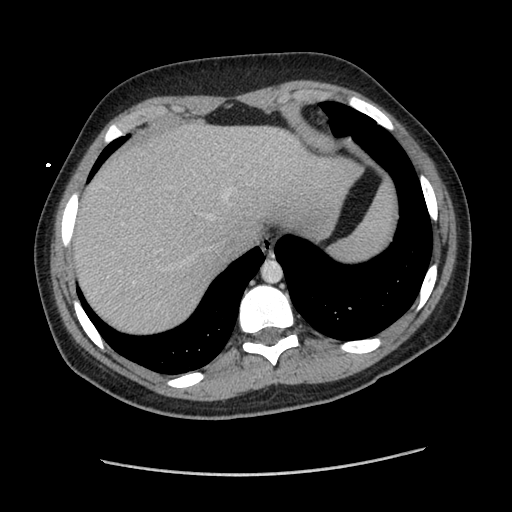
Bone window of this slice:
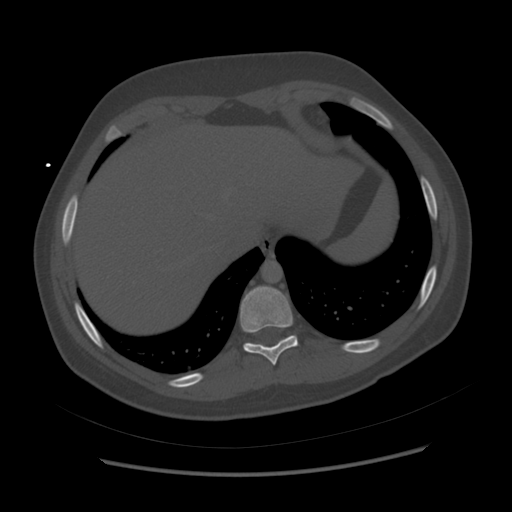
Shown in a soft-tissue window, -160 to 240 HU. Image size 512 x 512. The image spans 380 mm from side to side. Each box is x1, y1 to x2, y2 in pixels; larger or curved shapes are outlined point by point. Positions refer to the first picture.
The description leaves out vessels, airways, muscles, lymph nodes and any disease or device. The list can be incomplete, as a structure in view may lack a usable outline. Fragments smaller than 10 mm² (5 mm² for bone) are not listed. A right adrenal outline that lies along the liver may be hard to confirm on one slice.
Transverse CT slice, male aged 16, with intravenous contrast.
On this slice:
| Organ or tissue | Where |
|---|---|
| Liver | outline [176, 122, 202, 122, 218, 128, 279, 128, 292, 134, 311, 153, 352, 160, 361, 166, 361, 171, 349, 185, 335, 223, 325, 237, 312, 239, 289, 228, 273, 225, 213, 277, 182, 322, 158, 332, 131, 333, 105, 320, 86, 297, 74, 262, 75, 227, 84, 192, 99, 170, 143, 130] |
| Right lung | outline [253, 248, 259, 250, 259, 267, 241, 294, 233, 328, 220, 351, 195, 369, 188, 367, 179, 373, 162, 373, 125, 357, 102, 336, 84, 308, 86, 304, 102, 322, 120, 334, 154, 336, 168, 332, 186, 322, 210, 285]; outline [119, 138, 123, 138, 123, 142, 113, 150, 98, 167, 96, 167, 95, 164, 102, 151, 111, 142] |
| Spinal canal | outline [268, 327, 276, 329, 279, 334, 278, 340, 270, 345, 265, 344, 258, 339, 260, 333] |
| Esophagus | x1=261 y1=237 x2=272 y2=249 |
| Left lung | outline [323, 102, 336, 102, 368, 116, 402, 148, 419, 181, 431, 226, 431, 254, 415, 298, 386, 327, 360, 339, 331, 337, 302, 316, 292, 302, 284, 270, 274, 252, 281, 238, 294, 236, 338, 264, 358, 266, 386, 251, 398, 229, 400, 201, 394, 179, 351, 135, 332, 132, 330, 118, 321, 107] |
| Spleen | outline [386, 179, 389, 179, 391, 182, 396, 201, 396, 220, 386, 241, 373, 255, 362, 260, 350, 261, 333, 255, 330, 249, 349, 238, 358, 228] |
| Bones | outline [74, 195, 77, 198, 78, 203, 77, 211, 72, 234, 67, 243, 65, 244, 62, 239, 61, 233, 63, 212, 67, 203]; outline [76, 303, 80, 306, 95, 328, 99, 335, 102, 347, 97, 345, 90, 338, 80, 323, 75, 310, 74, 305]; x1=106 y1=125 x2=121 y2=141; outline [196, 372, 199, 373, 202, 376, 202, 378, 197, 383, 191, 386, 179, 388, 169, 384, 171, 380]; outline [258, 286, 274, 288, 285, 297, 292, 317, 290, 325, 286, 327, 277, 327, 274, 325, 265, 326, 255, 332, 245, 331, 242, 328, 240, 322, 242, 301, 248, 292]; outline [290, 335, 294, 335, 297, 338, 297, 345, 289, 347, 282, 351, 277, 357, 276, 362, 274, 364, 265, 356, 259, 353, 252, 353, 246, 351, 243, 348, 243, 345, 246, 342, 261, 344, 270, 347, 275, 345, 281, 339, 286, 338]; outline [373, 339, 377, 339, 379, 341, 379, 344, 374, 349, 368, 352, 360, 354, 348, 352, 342, 348, 344, 344, 347, 342]; outline [352, 98, 361, 100, 379, 110, 390, 121, 392, 126, 388, 128, 382, 125, 373, 117, 353, 106, 350, 103]; outline [433, 266, 435, 266, 436, 269, 436, 277, 432, 290, 423, 305, 418, 308, 420, 303, 422, 284, 427, 272]; outline [422, 177, 424, 177, 429, 182, 434, 192, 437, 204, 437, 216, 435, 219, 430, 214, 426, 204, 424, 192, 422, 189] |
| Skin surface | outline [272, 52, 317, 52, 354, 64, 377, 81, 441, 147, 459, 178, 469, 213, 471, 256, 461, 313, 450, 332, 437, 344, 370, 385, 333, 401, 233, 419, 185, 419, 134, 407, 78, 375, 64, 360, 54, 341, 42, 306, 34, 266, 36, 230, 44, 204, 87, 119, 116, 86, 142, 72, 176, 62] |